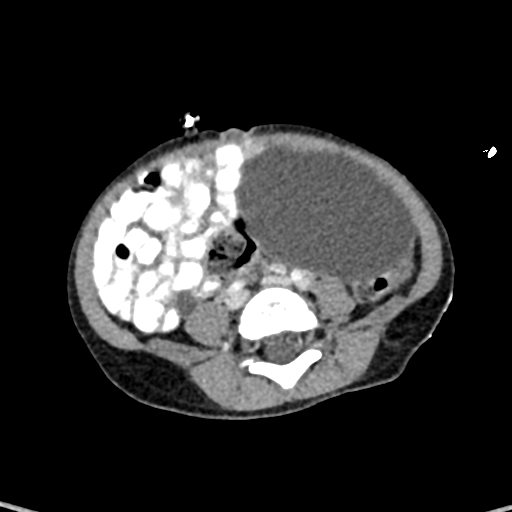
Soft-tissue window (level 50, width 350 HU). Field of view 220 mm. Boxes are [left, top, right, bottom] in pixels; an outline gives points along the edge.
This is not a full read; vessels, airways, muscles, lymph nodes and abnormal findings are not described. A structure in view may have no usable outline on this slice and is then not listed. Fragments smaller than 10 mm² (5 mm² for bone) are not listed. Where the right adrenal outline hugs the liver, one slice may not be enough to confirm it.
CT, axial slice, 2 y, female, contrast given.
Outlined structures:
- Small bowel: outline 244,138 261,138 264,142 241,160 237,168 239,175 231,188 237,211 208,234 201,253 201,270 219,283 219,290 214,293 178,292 172,301 180,322 169,331 137,329 134,300 130,296 126,296 112,314 96,289 92,274 96,232 111,204 138,172 152,164 183,154 202,153 219,144
- Large bowel: [118, 299, 132, 321]; outline 239,215 243,217 247,236 259,247 268,261 262,269 221,282 215,275 208,274 204,269 206,245 216,230; outline 412,254 413,255 411,269 406,279 400,285 372,301 358,302 356,300 352,291 353,285 371,280 400,268 405,264
- Bladder: outline 280,143 343,152 376,171 400,196 415,223 413,239 403,262 362,280 333,282 321,273 288,267 270,256 250,234 246,218 237,205 234,187 240,178 240,167 248,156
- Bone: outline 277,288 284,288 298,295 314,315 316,325 301,331 282,330 257,339 244,337 239,331 239,326 246,305 255,295 265,290; outline 309,349 318,350 321,353 321,356 306,368 290,388 284,388 279,383 265,375 252,373 249,370 248,365 242,365 244,361 250,359 254,362 266,362 277,365 285,365 293,361
- Body surface (skin): outline 188,121 220,128 276,122 322,128 380,155 427,198 449,238 454,263 453,289 437,326 396,377 284,415 222,420 183,415 147,405 126,394 106,376 80,336 70,312 67,268 72,244 86,212 106,185